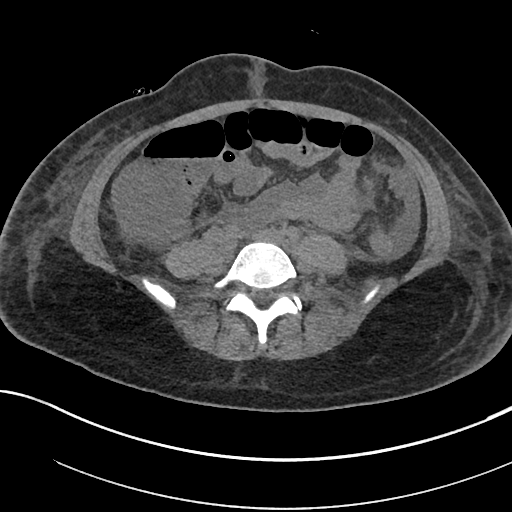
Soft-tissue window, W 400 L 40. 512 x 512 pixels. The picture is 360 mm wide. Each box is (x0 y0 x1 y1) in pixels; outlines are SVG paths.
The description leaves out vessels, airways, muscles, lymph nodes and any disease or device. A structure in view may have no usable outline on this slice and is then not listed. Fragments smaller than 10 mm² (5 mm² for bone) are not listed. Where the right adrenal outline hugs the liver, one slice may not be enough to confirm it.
Axial CT, girl aged 15.
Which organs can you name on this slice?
Small intestine and large intestine.
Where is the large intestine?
Outline M208 119L221 122L225 145L192 206V235L160 254L127 246L120 236L110 196L116 176L139 155L153 134Z; (361 174 376 198); (369 224 393 257); (370 159 390 176).
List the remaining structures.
Small intestine: outline M247 108H272L360 124L373 132L375 145L361 159L357 169L353 223L348 231L334 232L296 218L274 219L251 238L242 237L233 256L219 252L197 237L194 216L200 208L212 214L226 201L248 202L276 184L283 181L296 184L316 171L329 182L340 168L335 162L340 155L338 148L318 164L301 168L283 158L273 160L253 145L249 149L251 162L255 166L270 167L273 174L269 180L250 196L236 195L231 183L218 185L213 174L227 144L223 118Z
Bones: outline M145 280L151 284L159 286L167 292L173 298V306L165 304L158 299L146 287L144 283Z; (216 243 295 287); outline M239 293L246 296L260 311L269 309L277 300L284 296L294 304L296 303L294 300V296H296L300 301L301 308L298 309L295 313L286 312L277 315L272 319L267 325L265 332V341L262 343L258 338L256 323L242 311L227 308L232 298Z; (364 286 377 302)
Skin surface: outline M218 54H247L295 69L337 66L364 74L408 102L461 153L510 218L511 224V336L494 357L452 383L401 399L325 411L264 413L186 403L105 379L25 343L1 324V224L32 171L57 144L97 114L130 97L161 92L180 70Z